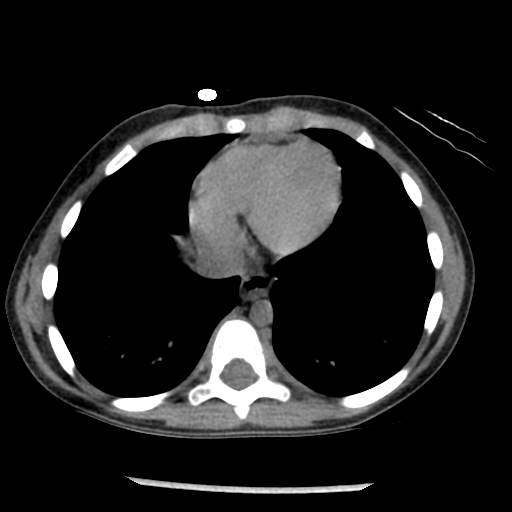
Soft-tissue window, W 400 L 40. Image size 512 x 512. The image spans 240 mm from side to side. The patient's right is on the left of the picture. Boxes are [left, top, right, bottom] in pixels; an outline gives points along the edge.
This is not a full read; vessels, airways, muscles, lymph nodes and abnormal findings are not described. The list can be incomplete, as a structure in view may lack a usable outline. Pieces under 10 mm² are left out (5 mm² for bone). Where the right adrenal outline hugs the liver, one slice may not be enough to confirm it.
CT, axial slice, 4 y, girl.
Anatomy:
| Organ or tissue | Where |
|---|---|
| Right lung | outline 217,134 230,134 233,138 212,153 193,177 185,201 187,224 179,233 166,232 168,243 161,253 201,278 223,280 236,276 239,279 237,300 216,323 199,358 178,383 151,395 109,393 92,383 78,368 56,322 54,297 64,243 91,194 145,148 168,140; 66.5 cm² |
| Heart | outline 303,138 327,149 339,169 339,200 330,220 313,239 263,266 233,275 211,276 192,224 192,203 198,176 212,161 234,146 249,143 284,145; 34.4 cm² |
| Spinal canal | [222, 358, 254, 389] |
| Esophagus | [240, 271, 272, 299]; 1.7 cm² |
| Left lung | outline 312,128 340,132 388,164 419,213 433,267 433,290 421,334 407,360 381,382 347,395 322,393 295,377 278,358 272,341 274,308 270,293 278,279 273,267 283,258 316,241 332,224 344,199 342,167 330,148 306,133; 61.2 cm² |
| Bones | [41, 265, 57, 298]; outline 50,327 53,327 57,330 71,356 73,361 71,373 69,373 62,366 52,347 49,337; [61, 202, 80, 236]; [106, 145, 135, 173]; [114, 394, 165, 411]; outline 232,320 246,322 254,330 262,349 267,379 284,387 289,393 285,400 267,396 256,398 248,405 247,413 243,418 236,413 233,404 220,397 212,396 196,404 190,400 191,391 209,381 216,337 221,327 with a hole 233,357 242,357 249,362 260,377 254,384 240,391 230,388 218,377 224,365; [227, 119, 244, 131]; outline 403,370 406,371 406,374 402,381 391,391 375,401 360,407 348,407 344,404 345,398 369,390; [357, 132, 373, 147]; [402, 173, 421, 205]; [425, 292, 442, 331]; [428, 233, 443, 267] |
| Skin surface | outline 288,94 334,98 372,114 407,145 451,203 469,242 474,277 469,310 449,356 418,389 396,405 362,425 323,435 227,439 168,437 112,425 63,403 24,362 4,303 8,281 22,246 62,181 107,132 139,112 168,105 225,106 |